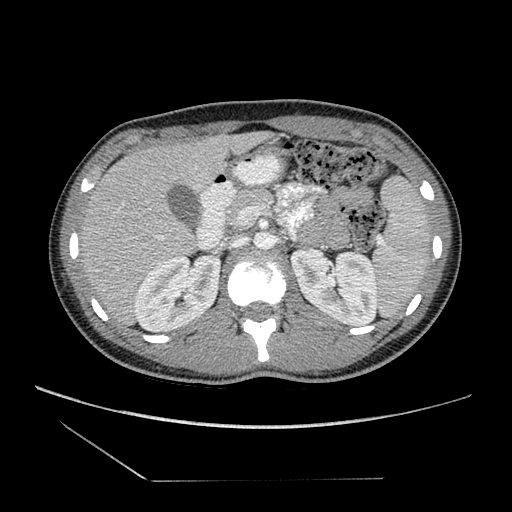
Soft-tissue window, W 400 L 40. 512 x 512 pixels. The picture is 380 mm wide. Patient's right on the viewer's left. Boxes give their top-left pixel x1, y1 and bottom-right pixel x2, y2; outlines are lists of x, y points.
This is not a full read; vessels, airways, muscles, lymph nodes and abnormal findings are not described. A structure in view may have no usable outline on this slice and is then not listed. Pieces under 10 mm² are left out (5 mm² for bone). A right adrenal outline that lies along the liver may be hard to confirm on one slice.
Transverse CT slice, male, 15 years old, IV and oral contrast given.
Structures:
The vertebral canal is at outline [257, 300, 261, 300, 267, 303, 270, 309, 269, 316, 263, 320, 254, 320, 250, 318, 247, 312, 248, 306, 252, 302]. The liver is at outline [262, 131, 274, 133, 247, 151, 232, 155, 199, 195, 186, 183, 177, 183, 166, 191, 165, 202, 169, 211, 193, 233, 196, 248, 191, 253, 170, 257, 154, 265, 135, 289, 134, 323, 130, 325, 116, 320, 92, 287, 80, 245, 84, 213, 102, 176, 121, 159, 146, 148]. Gallbladder at outline [178, 185, 184, 185, 188, 187, 196, 196, 201, 206, 201, 219, 198, 225, 192, 230, 190, 230, 175, 216, 168, 205, 167, 193, 171, 188]. The spleen is at outline [393, 175, 405, 178, 423, 202, 429, 219, 430, 251, 425, 274, 413, 295, 397, 312, 384, 318, 378, 312, 378, 286, 372, 256, 388, 220, 388, 210, 381, 199, 381, 188, 384, 181]. The stomach is at outline [271, 143, 276, 144, 287, 167, 285, 174, 279, 181, 265, 187, 248, 187, 236, 183, 230, 177, 228, 168, 236, 159, 256, 148]. Pancreas at outline [263, 188, 267, 189, 272, 194, 272, 202, 267, 205, 251, 205, 244, 207, 237, 214, 235, 226, 239, 230, 251, 229, 252, 231, 236, 239, 228, 240, 225, 234, 226, 210, 234, 197, 238, 193, 246, 189]. Duodenum at outline [219, 174, 224, 174, 228, 178, 236, 192, 224, 212, 224, 228, 220, 242, 214, 248, 205, 251, 199, 247, 195, 236, 195, 231, 201, 224, 204, 214, 201, 196]. Small bowel at outline [287, 182, 301, 182, 328, 191, 340, 186, 369, 186, 374, 190, 374, 194, 363, 203, 345, 203, 339, 208, 349, 233, 349, 244, 343, 248, 322, 248, 293, 241, 278, 225, 273, 212, 274, 188]. The large bowel is at outline [289, 136, 312, 138, 336, 145, 369, 148, 383, 157, 386, 172, 375, 182, 357, 186, 344, 181, 332, 189, 327, 189, 321, 185, 307, 183, 297, 177, 296, 160, 280, 151, 279, 141]; outline [375, 198, 379, 200, 385, 211, 385, 221, 375, 236, 372, 247, 368, 251, 359, 252, 353, 246, 352, 234, 342, 216, 341, 208, 346, 205, 365, 204]. The right kidney is at outline [204, 255, 216, 256, 220, 261, 218, 289, 210, 307, 192, 321, 172, 330, 155, 332, 142, 327, 134, 314, 134, 301, 136, 290, 146, 274, 156, 265, 175, 257, 187, 257, 189, 265, 192, 266, 197, 258]. Left kidney at outline [297, 249, 319, 250, 332, 263, 343, 252, 357, 252, 367, 257, 375, 276, 375, 317, 363, 325, 349, 326, 308, 301, 300, 289, 290, 259]. Bone: x1=70 y1=234 x2=78 y2=257; x1=82 y1=180 x2=92 y2=191; x1=92 y1=300 x2=107 y2=319; x1=145 y1=335 x2=167 y2=343; outline [241, 263, 248, 264, 245, 267, 247, 271, 251, 269, 263, 271, 268, 280, 273, 275, 273, 270, 271, 268, 273, 265, 285, 283, 285, 290, 280, 299, 275, 303, 268, 303, 263, 300, 252, 301, 246, 305, 235, 303, 228, 293, 228, 279, 235, 267]; outline [269, 318, 273, 318, 275, 320, 275, 329, 270, 334, 265, 345, 268, 357, 266, 360, 261, 361, 258, 358, 257, 346, 252, 336, 244, 330, 244, 323, 246, 320, 261, 323]; x1=351 y1=326 x2=372 y2=334; x1=406 y1=295 x2=420 y2=313; x1=420 y1=182 x2=433 y2=199; x1=432 y1=237 x2=441 y2=257. Body surface (skin) at outline [286, 98, 330, 102, 379, 114, 401, 128, 437, 169, 459, 217, 461, 255, 453, 288, 436, 319, 409, 348, 388, 363, 356, 377, 327, 383, 299, 383, 277, 377, 256, 377, 227, 385, 171, 383, 139, 375, 105, 357, 68, 316, 50, 270, 48, 242, 52, 217, 73, 171, 107, 132, 124, 122, 200, 104].